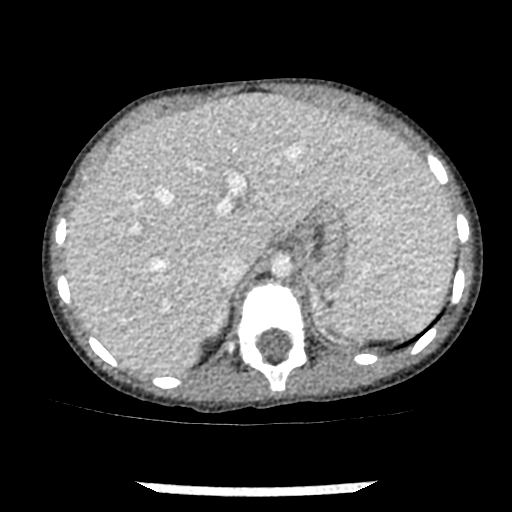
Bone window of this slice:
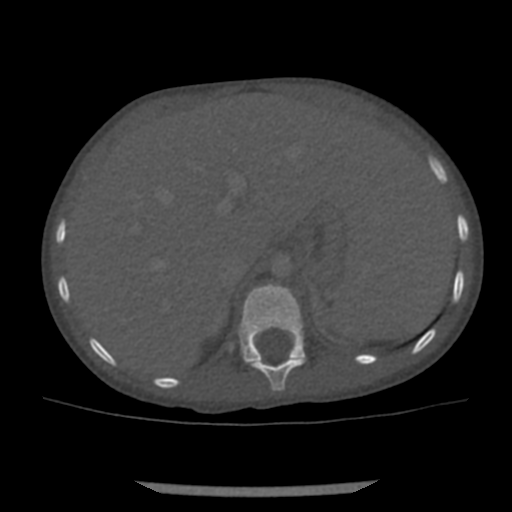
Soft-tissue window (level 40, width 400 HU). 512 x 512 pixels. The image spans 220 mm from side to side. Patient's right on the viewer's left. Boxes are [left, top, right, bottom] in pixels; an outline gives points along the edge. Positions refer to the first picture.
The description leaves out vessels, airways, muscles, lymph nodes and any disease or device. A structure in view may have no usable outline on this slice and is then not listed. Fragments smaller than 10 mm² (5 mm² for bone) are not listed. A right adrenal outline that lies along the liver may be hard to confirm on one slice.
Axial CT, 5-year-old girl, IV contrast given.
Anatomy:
Vertebral canal: [258, 329, 288, 360]. Liver at outline 246,92 274,94 329,108 377,124 385,128 388,135 351,185 344,207 324,199 311,211 289,222 255,261 249,263 236,256 222,263 219,276 224,296 203,328 199,356 192,368 174,375 140,373 109,351 76,310 67,271 69,220 102,161 131,131 158,118. The spleen is at outline 389,138 399,138 411,146 443,190 455,233 453,273 438,308 419,329 388,339 348,336 338,332 328,317 328,309 345,270 348,200 359,178. Stomach at outline 324,202 329,202 343,210 345,228 341,275 334,293 326,300 322,299 316,282 296,263 290,239 294,223 312,213. Right adrenal at [205, 304, 228, 336]. Left adrenal: outline 305,276 312,280 317,290 318,314 321,325 333,335 341,339 353,341 354,344 352,347 342,346 329,341 319,332 314,325 311,311 311,299 305,282. The bone is at [55, 219, 66, 244]; [57, 276, 70, 302]; [89, 337, 116, 366]; [153, 377, 179, 388]; outline 269,283 289,289 299,306 303,325 301,329 305,361 290,370 282,390 273,390 267,377 244,361 238,334 243,305 248,293 255,287 with a hole 272,326 287,330 293,340 288,358 276,366 262,362 254,343 257,334; [354, 354, 377, 364]; [411, 328, 436, 354]; [428, 155, 447, 183]; [452, 269, 464, 302]; [456, 214, 468, 241]. Body surface (skin): outline 268,78 320,79 357,88 399,109 435,140 461,175 479,221 482,274 472,311 450,346 426,368 397,384 356,397 209,414 157,405 127,395 106,383 82,361 51,312 44,288 42,246 55,196 82,148 110,118 133,101 169,88.